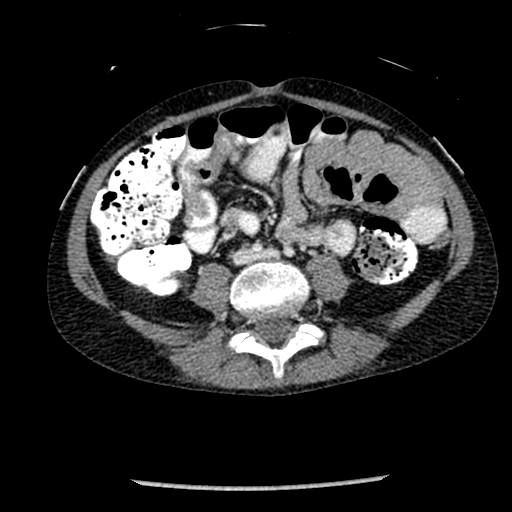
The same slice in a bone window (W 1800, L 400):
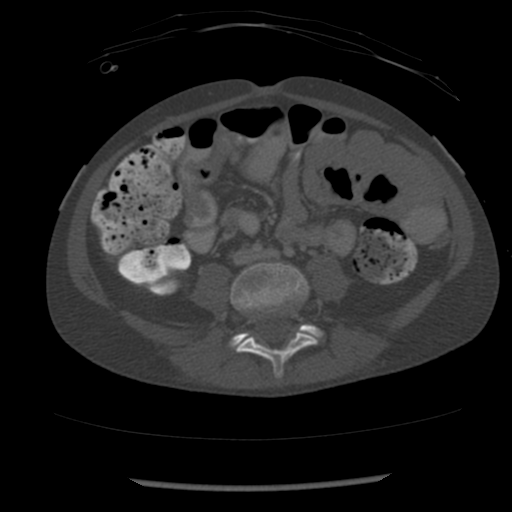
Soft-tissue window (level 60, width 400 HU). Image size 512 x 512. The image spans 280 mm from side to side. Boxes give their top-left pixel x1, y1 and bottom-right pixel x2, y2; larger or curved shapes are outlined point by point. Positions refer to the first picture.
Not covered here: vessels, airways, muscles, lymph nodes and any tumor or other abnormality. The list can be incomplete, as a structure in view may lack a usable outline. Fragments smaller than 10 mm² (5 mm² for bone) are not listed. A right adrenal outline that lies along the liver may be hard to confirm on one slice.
Transverse CT slice, girl, 9 years old.
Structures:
[{"structure": "large intestine", "location": ["outline [172, 125, 183, 127, 185, 137, 172, 169, 181, 188, 182, 200, 179, 211, 169, 220, 169, 233, 182, 239, 191, 260, 180, 276, 177, 291, 164, 296, 127, 280, 119, 273, 116, 259, 102, 249, 90, 214, 96, 193, 106, 184, 120, 160, 146, 145, 157, 131]", "outline [373, 215, 386, 216, 396, 221, 417, 248, 418, 258, 415, 267, 409, 275, 398, 282, 373, 283, 360, 277, 353, 269, 351, 261, 357, 244, 360, 222]"]},
{"structure": "small intestine", "location": ["outline [261, 99, 281, 107, 293, 103, 315, 106, 327, 115, 344, 118, 348, 137, 361, 129, 374, 130, 386, 142, 393, 142, 417, 156, 441, 188, 447, 217, 443, 233, 436, 240, 421, 244, 390, 215, 370, 211, 359, 204, 321, 207, 304, 190, 300, 162, 297, 187, 307, 211, 304, 222, 328, 224, 335, 219, 348, 219, 356, 228, 355, 242, 348, 254, 339, 255, 324, 245, 275, 237, 273, 232, 284, 207, 282, 192, 277, 197, 263, 185, 242, 175, 227, 160, 208, 187, 218, 205, 215, 220, 219, 219, 226, 206, 235, 206, 254, 212, 260, 221, 259, 229, 248, 235, 236, 227, 224, 227, 217, 233, 208, 252, 195, 251, 183, 237, 186, 229, 183, 219, 185, 197, 176, 172, 176, 164, 186, 146, 187, 127, 199, 117, 214, 117, 230, 108]"]},
{"structure": "skeleton", "location": ["outline [275, 263, 289, 265, 303, 276, 308, 286, 306, 295, 302, 295, 301, 299, 296, 296, 292, 299, 286, 299, 279, 305, 265, 306, 261, 309, 255, 307, 252, 309, 236, 308, 231, 302, 230, 294, 237, 276, 245, 269]", "outline [302, 324, 311, 324, 318, 328, 322, 334, 317, 339, 318, 341, 316, 344, 302, 347, 292, 354, 283, 363, 282, 373, 278, 377, 275, 375, 274, 367, 269, 359, 251, 352, 237, 352, 230, 345, 231, 339, 236, 334, 247, 332, 253, 336, 257, 343, 272, 350, 280, 350, 283, 349, 295, 336, 295, 333]"]},
{"structure": "outer skin contour", "location": ["outline [297, 77, 330, 80, 385, 102, 434, 137, 458, 164, 483, 210, 497, 258, 497, 292, 482, 328, 460, 346, 423, 363, 284, 396, 212, 393, 140, 381, 111, 371, 74, 349, 52, 320, 46, 276, 50, 243, 60, 207, 80, 170, 128, 122, 180, 92, 226, 80, 265, 86]"]}]